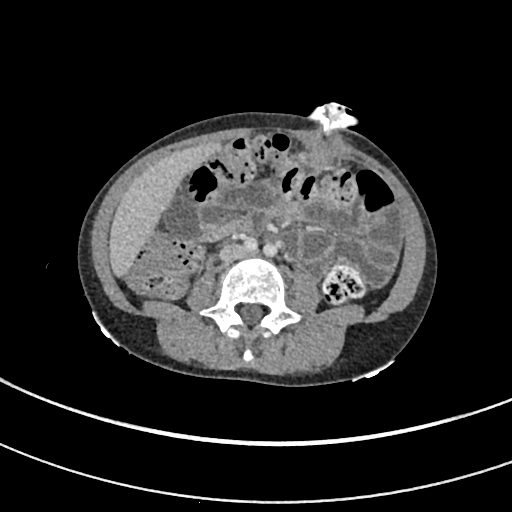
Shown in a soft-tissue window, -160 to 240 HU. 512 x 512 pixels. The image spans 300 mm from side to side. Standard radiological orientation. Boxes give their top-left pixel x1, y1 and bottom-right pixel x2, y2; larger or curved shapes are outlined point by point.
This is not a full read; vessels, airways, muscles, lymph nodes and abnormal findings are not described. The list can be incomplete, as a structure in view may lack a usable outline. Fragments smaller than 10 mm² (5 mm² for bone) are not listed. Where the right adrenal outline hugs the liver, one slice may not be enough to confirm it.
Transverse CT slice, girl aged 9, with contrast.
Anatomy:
[{"structure": "liver", "location": ["outline [208, 142, 220, 145, 184, 174, 125, 271, 119, 276, 116, 275, 110, 258, 109, 242, 114, 214, 126, 191, 142, 172, 161, 158]"], "area": "area 17.2 cm²"},
{"structure": "large bowel", "location": ["outline [153, 230, 165, 237, 198, 243, 206, 248, 200, 269, 190, 276, 188, 292, 179, 299, 168, 300, 138, 295, 123, 280]", "outline [274, 131, 281, 131, 291, 138, 294, 154, 312, 170, 351, 168, 356, 186, 352, 205, 336, 209, 314, 199, 301, 201, 285, 197, 280, 193, 276, 175, 264, 165, 257, 167, 254, 179, 247, 184, 222, 184, 209, 203, 201, 204, 192, 199, 186, 185, 197, 165, 239, 136, 253, 138, 259, 133]", "x1=322 y1=264 x2=366 y2=305"], "area": "area 42.2 cm²"},
{"structure": "small bowel", "location": ["outline [360, 168, 378, 172, 389, 183, 399, 202, 402, 217, 403, 239, 399, 258, 390, 280, 379, 288, 369, 285, 356, 265, 345, 262, 333, 263, 318, 279, 294, 263, 280, 240, 261, 242, 253, 235, 235, 231, 214, 242, 199, 242, 168, 235, 160, 227, 162, 214, 180, 188, 193, 203, 206, 206, 218, 197, 225, 185, 248, 187, 261, 179, 273, 180, 284, 199, 316, 202, 329, 210, 346, 211, 357, 200, 356, 171]"], "area": "area 50.7 cm²"},
{"structure": "stomach", "location": ["x1=301 y1=144 x2=336 y2=168"], "area": "area 2.4 cm²"},
{"structure": "bone", "location": ["outline [250, 259, 264, 260, 276, 269, 283, 283, 284, 303, 299, 317, 275, 333, 261, 324, 271, 311, 269, 306, 259, 301, 240, 301, 234, 306, 234, 311, 241, 321, 231, 326, 237, 332, 237, 335, 233, 337, 223, 331, 216, 321, 203, 311, 213, 307, 219, 301, 222, 284, 228, 272, 240, 262]", "x1=244 y1=351 x2=251 y2=359"]},
{"structure": "body surface (skin)", "location": ["outline [239, 112, 306, 114, 318, 121, 324, 130, 346, 128, 356, 132, 375, 144, 396, 165, 421, 202, 433, 232, 437, 256, 433, 293, 412, 337, 392, 362, 379, 372, 352, 381, 299, 387, 187, 375, 135, 356, 112, 341, 98, 325, 78, 270, 78, 239, 94, 198, 126, 162, 160, 138, 195, 122]"]}]